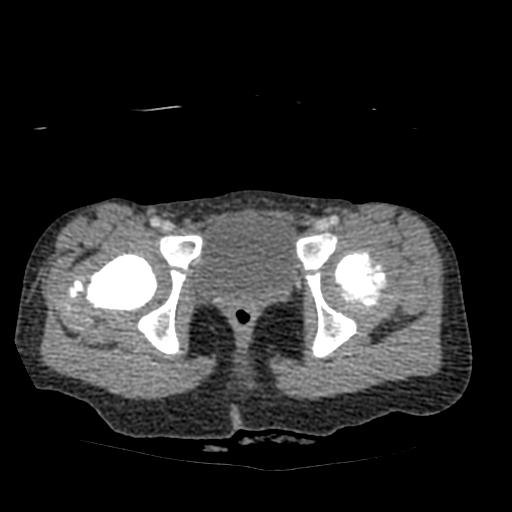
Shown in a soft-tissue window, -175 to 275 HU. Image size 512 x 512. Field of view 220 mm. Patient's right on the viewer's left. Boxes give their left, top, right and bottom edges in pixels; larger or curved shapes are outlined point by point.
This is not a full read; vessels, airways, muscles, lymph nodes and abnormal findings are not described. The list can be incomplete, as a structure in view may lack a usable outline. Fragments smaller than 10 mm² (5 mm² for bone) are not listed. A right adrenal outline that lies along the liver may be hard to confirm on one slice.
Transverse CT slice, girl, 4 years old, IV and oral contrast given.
Anatomy:
| Structure | Location |
|---|---|
| Urinary bladder | outline (234, 217) (278, 220) (294, 227) (295, 275) (289, 292) (278, 296) (201, 298) (198, 295) (196, 270) (206, 230) (216, 222); 13.4 cm² |
| Rectum | outline (233, 303) (253, 304) (260, 309) (260, 312) (253, 324) (248, 346) (245, 349) (242, 349) (238, 346) (234, 329) (226, 316) (226, 308); 1.9 cm² |
| Right femoral head | left=69, top=282, right=81, bottom=297; outline (128, 254) (141, 257) (153, 272) (156, 287) (151, 297) (143, 304) (129, 308) (110, 308) (93, 304) (88, 295) (91, 276) (104, 266); 5.6 cm² |
| Left femoral head | outline (358, 253) (373, 256) (378, 261) (383, 275) (383, 296) (378, 302) (369, 307) (359, 307) (349, 302) (340, 290) (336, 274) (337, 266) (342, 259); 3.9 cm² |
| Other bones | outline (172, 270) (184, 274) (185, 278) (178, 294) (174, 312) (174, 330) (178, 342) (178, 350) (175, 353) (167, 354) (153, 345) (137, 326) (142, 317) (159, 308) (167, 301) (172, 290) (172, 277) (170, 273); outline (185, 235) (197, 235) (201, 238) (202, 242) (199, 254) (188, 263) (186, 269) (170, 265) (160, 251) (160, 241) (162, 238) (167, 236); outline (325, 234) (329, 234) (330, 238) (333, 236) (336, 238) (334, 250) (317, 269) (306, 269) (304, 267) (303, 262) (298, 256) (296, 245) (297, 242) (301, 238); outline (318, 272) (320, 275) (320, 291) (324, 301) (330, 308) (351, 319) (356, 326) (355, 333) (322, 357) (314, 355) (312, 349) (318, 331) (318, 312) (306, 278) (306, 276) (314, 275) |
| Skin surface | outline (246, 190) (396, 204) (414, 210) (436, 224) (448, 239) (457, 260) (469, 327) (471, 370) (460, 396) (448, 407) (434, 413) (386, 415) (314, 439) (251, 439) (209, 446) (180, 439) (124, 435) (84, 403) (47, 389) (32, 377) (16, 340) (17, 313) (31, 252) (55, 220) (76, 208) (109, 199) (159, 203) |